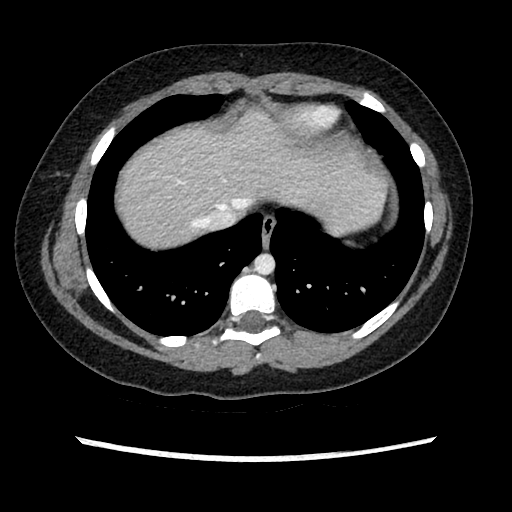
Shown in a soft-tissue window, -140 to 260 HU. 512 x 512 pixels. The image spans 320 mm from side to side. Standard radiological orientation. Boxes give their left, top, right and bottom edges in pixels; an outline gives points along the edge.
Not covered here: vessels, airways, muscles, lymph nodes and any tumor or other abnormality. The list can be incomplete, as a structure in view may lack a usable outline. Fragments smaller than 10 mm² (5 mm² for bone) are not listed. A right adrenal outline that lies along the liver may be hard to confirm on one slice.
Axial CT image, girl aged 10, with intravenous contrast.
Outlined structures:
The right lung is at outline (210, 94) (221, 97) (214, 111) (156, 133) (129, 154) (115, 175) (111, 210) (132, 244) (156, 254) (178, 250) (258, 214) (261, 217) (261, 248) (231, 280) (225, 304) (208, 327) (190, 335) (159, 335) (127, 317) (102, 286) (92, 266) (86, 241) (88, 196) (98, 163) (112, 141) (136, 117) (169, 96) with a hole (166, 293) (176, 295) (173, 302) (165, 296). Liver: outline (251, 105) (267, 114) (304, 146) (337, 129) (346, 129) (358, 136) (376, 154) (388, 175) (388, 189) (380, 219) (366, 229) (332, 235) (318, 217) (297, 205) (234, 196) (226, 203) (217, 204) (209, 213) (193, 219) (191, 226) (204, 232) (182, 245) (159, 249) (136, 241) (114, 207) (117, 179) (130, 156) (159, 135) (179, 126) (202, 125) (225, 131). Spinal canal at left=239, top=310, right=265, bottom=332. Esophagus at left=262, top=215, right=275, bottom=249. Left lung: outline (350, 101) (380, 114) (407, 145) (421, 178) (423, 243) (405, 284) (383, 308) (354, 327) (342, 331) (317, 331) (297, 323) (278, 300) (276, 260) (270, 250) (270, 239) (278, 223) (277, 212) (284, 210) (309, 218) (320, 232) (352, 251) (366, 251) (377, 245) (398, 226) (400, 219) (400, 190) (396, 178) (384, 154) (364, 138) (349, 113) (346, 105). Heart at left=272, top=102, right=341, bottom=144. Spleen at left=342, top=239, right=363, bottom=247. Bones at left=75, top=199, right=86, bottom=233; outline (88, 269) (93, 273) (107, 296) (112, 310) (100, 301) (91, 288) (86, 274); outline (111, 128) (113, 128) (113, 136) (102, 155) (93, 164) (91, 162) (91, 155) (98, 142); left=161, top=336, right=185, bottom=347; outline (274, 327) (276, 327) (279, 330) (279, 333) (256, 345) (250, 344) (243, 340) (220, 338) (227, 329) (231, 329) (236, 332) (244, 331) (252, 334) (257, 334) (265, 329) (271, 329); left=231, top=275, right=273, bottom=316; outline (395, 303) (395, 309) (390, 316) (375, 329) (359, 338) (353, 336) (368, 320); left=360, top=93, right=383, bottom=111; left=410, top=143, right=425, bottom=166; left=424, top=202, right=432, bottom=230. The skin surface is at outline (283, 42) (341, 44) (384, 59) (419, 88) (453, 134) (469, 174) (472, 217) (463, 266) (445, 313) (431, 334) (409, 355) (375, 375) (330, 391) (218, 399) (203, 395) (160, 395) (107, 379) (78, 361) (49, 333) (30, 305) (18, 276) (14, 253) (16, 218) (40, 158) (66, 117) (88, 92) (111, 72) (136, 58) (192, 44).